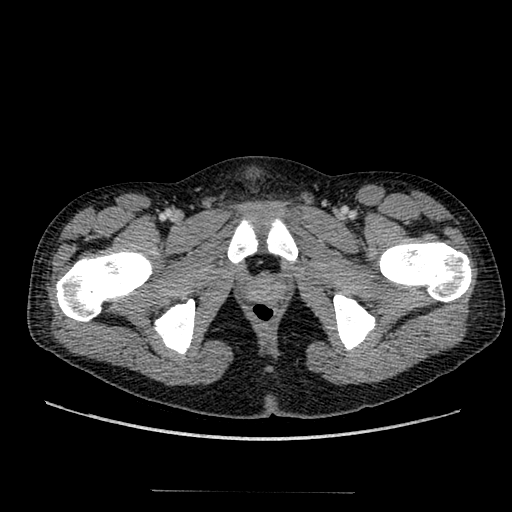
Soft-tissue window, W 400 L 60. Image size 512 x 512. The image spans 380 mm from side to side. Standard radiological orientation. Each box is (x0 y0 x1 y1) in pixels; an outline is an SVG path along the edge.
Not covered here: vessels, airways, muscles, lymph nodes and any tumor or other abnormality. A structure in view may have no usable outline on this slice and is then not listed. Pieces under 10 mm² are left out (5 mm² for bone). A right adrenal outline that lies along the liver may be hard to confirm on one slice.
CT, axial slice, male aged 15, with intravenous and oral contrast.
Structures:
Upper right femur: outline M121 252L137 253L151 262L152 270L147 280L128 293L101 297L99 299L101 311L93 319L79 321L68 317L58 303L56 283L81 260Z. The prostate gland is at (241 275 286 302). Rectum at (249 303 277 330). Upper left femur at outline M434 242L452 246L469 259L470 283L458 297L437 300L429 294L427 283L402 284L382 274L380 260L388 248L400 244Z. The remaining bones are at (155 299 195 354); (227 220 257 263); (267 219 298 260); (333 294 374 349). Body surface (skin): outline M243 156L283 158L330 175L401 172L430 180L448 191L481 227L497 266L504 307L501 325L493 341L453 371L392 403L335 419L307 421L287 417H210L153 403L69 365L34 340L27 319L32 264L45 230L65 206L79 196L104 186L126 182H176L224 160Z.